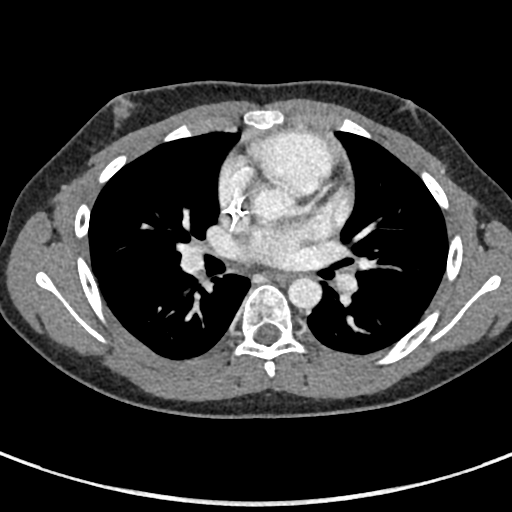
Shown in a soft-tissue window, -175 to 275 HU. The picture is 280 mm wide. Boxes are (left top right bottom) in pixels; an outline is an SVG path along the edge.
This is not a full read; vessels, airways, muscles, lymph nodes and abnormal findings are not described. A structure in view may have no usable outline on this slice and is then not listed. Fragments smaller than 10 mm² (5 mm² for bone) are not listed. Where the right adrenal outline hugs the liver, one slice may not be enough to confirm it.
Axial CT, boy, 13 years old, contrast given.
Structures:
| Structure | Location |
|---|---|
| Spinal canal | (255 323 278 345) |
| Right lung | outline M215 132L235 134L237 138L217 169L215 197L219 212L202 237H197L192 231V209L187 205L181 207V227L187 238L175 242V250L179 253L177 265L196 282L179 294L184 299L191 293L193 299L183 323L196 314L201 328L206 326L200 309L201 292L214 293L213 278L234 274L246 278L249 286L223 334L202 353L176 359L147 345L128 330L110 308L92 267L88 233L90 215L110 179L131 162L161 144Z with a hole M143 221L153 225L156 229L153 231L139 230V225Z; (205 257 223 275); about 65.5 cm² on this slice |
| Left lung | outline M339 132L371 140L405 165L424 184L437 204L447 237L445 268L416 323L392 343L366 353L334 349L318 339L308 325V317L322 300L325 287L330 288L337 301L347 308L359 289V272L377 268L402 270L397 265L379 263L377 257L370 259L356 254L353 248L377 227L381 217L363 227L349 241L342 240V230L356 201V178L348 151L337 135Z with a hole M347 313L354 317L359 327L370 333H355L345 323Z; outline M344 259L351 260L347 264L335 267L333 269L332 277L327 279L320 274V271L329 268Z; about 50.7 cm² on this slice |
| Heart | outline M284 128L331 132L351 168L354 198L337 234L341 252L334 261L316 269L291 271L232 259L213 250L207 238V230L219 224V173L228 154L249 136Z; about 50.4 cm² on this slice |
| Esophagus | (259 267 294 287); about 1.4 cm² on this slice |
| Skeleton | outline M39 272H43L50 279L55 288L68 305L83 321L97 332L103 338L104 341H100L93 336L70 313L63 302L54 293L50 290L43 288L37 283L36 275Z; (74 205 89 237); outline M79 258L83 260L95 282L99 294L101 314L103 317L102 320L94 311L83 290L77 265V261Z; (99 156 125 182); (165 125 190 140); outline M264 285L274 287L283 296L289 310L291 337L302 346L303 351H289L270 359L249 353L238 355L235 353L236 348L246 338L242 329L245 301L254 290Z with a hole M265 321L274 323L282 332L281 337L268 347L257 344L252 339L255 329Z; (245 111 283 129); (264 361 274 376); (340 119 369 137); outline M435 312L437 313V318L433 327L415 348L403 357L393 362H379L391 351L403 337L428 316Z; outline M424 172L430 175L443 190L448 203L447 207H443L440 205L424 182L422 177V174Z; outline M494 275L499 276V285L495 289L486 291L478 296L464 311L460 318L444 334L432 341L431 338L443 329L482 286Z; (447 236 462 279) |
| Outer skin contour | outline M196 80H233L262 85L300 80H339L395 94L434 116L477 165L510 193V346L452 381L402 403L356 413L283 419H208L144 409L79 383L37 353L1 321L0 315L1 232L16 199L28 181L113 98L134 90Z |